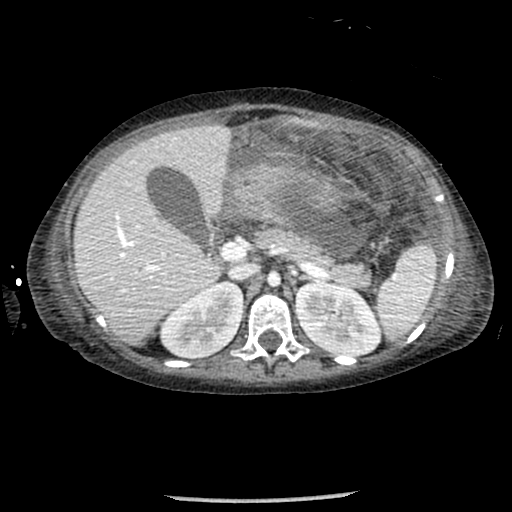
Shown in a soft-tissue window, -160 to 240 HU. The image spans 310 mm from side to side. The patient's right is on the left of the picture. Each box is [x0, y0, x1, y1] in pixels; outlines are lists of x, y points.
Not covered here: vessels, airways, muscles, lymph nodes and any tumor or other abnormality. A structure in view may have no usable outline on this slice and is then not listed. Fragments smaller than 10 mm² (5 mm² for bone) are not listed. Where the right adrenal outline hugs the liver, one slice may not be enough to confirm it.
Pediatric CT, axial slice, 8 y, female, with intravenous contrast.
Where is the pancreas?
Outline 268,227 293,232 306,238 321,247 336,264 363,262 372,272 370,284 366,287 356,287 337,281 332,278 332,273 329,270 316,263 303,258 295,259 288,257 287,254 290,248 286,246 275,245 258,248 254,243 252,235 257,230.
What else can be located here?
Spinal canal: outline 267,329 275,330 281,336 282,339 281,343 273,351 269,351 261,346 257,340 258,336
Liver: outline 200,126 227,127 231,133 222,202 217,212 211,215 206,211 193,179 172,165 151,166 144,177 144,188 148,200 162,218 200,251 214,257 219,264 219,272 213,281 166,311 142,340 123,341 86,297 79,282 74,241 82,205 99,176 123,153 155,136; outline 278,119 307,120 336,128 318,129 305,127 282,127 278,129 276,123
Gallbladder: outline 156,166 169,166 191,179 207,221 224,234 223,240 214,249 201,247 187,237 171,224 154,205 146,190 146,179 148,172
Spleen: outline 421,244 427,244 435,253 436,269 433,287 413,326 390,341 380,321 377,295 382,283 394,274 401,255 408,249
Stomach: outline 280,162 307,164 338,182 347,196 345,207 329,210 321,206 307,189 283,188 277,192 276,204 289,225 240,219 227,201 227,187 231,177 250,164
Left adrenal gland: outline 287,273 289,273 292,278 307,276 313,279 297,279 295,282 296,288 294,292 287,276
Right kidney: outline 220,282 237,285 243,297 241,318 233,337 218,351 202,357 188,358 169,351 160,338 164,320 198,292
Left kidney: outline 314,282 340,284 360,294 380,329 380,341 372,351 358,356 341,356 323,349 309,338 298,321 296,295 302,286
Skeleton: [97, 316, 105, 326]; [166, 360, 188, 367]; outline 264,295 275,296 285,303 289,314 291,333 300,345 308,349 307,352 304,352 294,361 290,360 285,354 276,354 282,342 282,337 273,327 266,328 257,338 257,342 266,352 266,356 259,355 245,361 231,353 235,350 241,351 246,344 249,334 251,307 257,299; [335, 356, 355, 364]; [408, 324, 424, 342]; [445, 253, 453, 277]
Outer skin contour: outline 9,292 16,292 20,295 20,314 16,319 11,315 6,304 5,297; outline 261,86 300,88 359,104 405,129 439,162 477,225 493,273 491,312 484,328 472,341 407,371 354,387 317,393 222,395 174,391 122,377 87,360 45,327 22,292 28,250 53,200 87,154 120,124 163,102 199,92